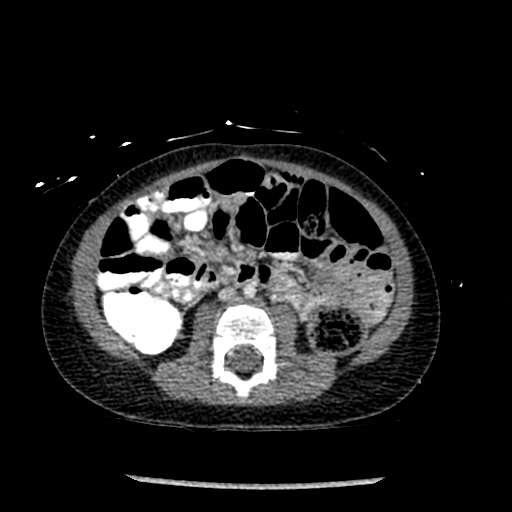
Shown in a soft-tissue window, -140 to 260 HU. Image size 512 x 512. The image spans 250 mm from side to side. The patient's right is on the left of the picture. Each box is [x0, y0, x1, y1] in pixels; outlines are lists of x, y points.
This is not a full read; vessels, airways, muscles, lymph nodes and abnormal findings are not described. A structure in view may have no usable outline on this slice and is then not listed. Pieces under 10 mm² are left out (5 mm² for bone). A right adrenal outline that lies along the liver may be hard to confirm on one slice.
Pediatric CT, axial slice, male, younger than 2 years, with intravenous and oral contrast.
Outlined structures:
[{"structure": "small intestine", "location": ["outline 234,157 321,180 353,195 367,208 389,245 395,279 391,307 372,330 369,330 359,309 337,301 316,304 301,322 289,303 275,293 248,282 239,287 221,285 204,295 186,313 166,348 155,354 141,351 136,341 129,292 97,288 96,266 102,234 115,214 135,198"]},
{"structure": "large intestine", "location": ["[100, 291, 135, 345]", "outline 325,303 345,304 356,309 361,314 367,325 368,335 358,349 342,356 325,356 312,351 306,334 306,320 316,306"]},
{"structure": "bones", "location": ["outline 237,305 248,305 263,310 273,328 270,335 275,339 275,377 266,383 253,385 245,396 238,395 236,388 230,383 214,377 212,367 213,344 214,338 218,336 216,331 218,322 229,307 with a hole 240,343 253,344 264,356 263,369 247,381 240,380 231,372 225,371 223,367 224,354"]},
{"structure": "skin surface", "location": ["outline 198,142 233,145 290,142 317,148 359,169 398,206 423,245 439,295 439,335 433,358 421,380 401,401 372,417 324,429 193,429 124,419 83,397 62,377 48,352 41,317 46,275 62,238 88,202 118,176 172,148"]}]